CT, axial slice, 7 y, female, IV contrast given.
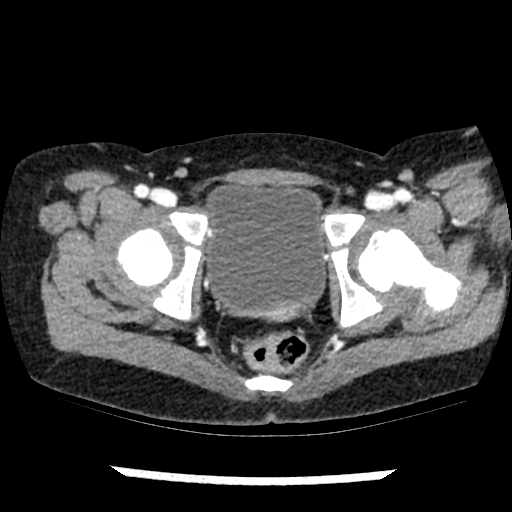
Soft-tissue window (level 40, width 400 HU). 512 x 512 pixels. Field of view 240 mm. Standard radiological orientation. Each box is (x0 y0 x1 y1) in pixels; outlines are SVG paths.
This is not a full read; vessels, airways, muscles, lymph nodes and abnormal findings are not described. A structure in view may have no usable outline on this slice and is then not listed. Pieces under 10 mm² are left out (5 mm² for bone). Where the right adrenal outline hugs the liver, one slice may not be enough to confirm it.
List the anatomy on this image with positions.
[{"structure": "right femoral head", "location": ["(117 229 172 285)"], "area": "about 5.2 cm² on this slice"},
{"structure": "urinary bladder", "location": ["outline M223 186L273 191L303 189L316 196L324 286L314 303L292 302L271 312H256L228 307L217 298L208 276L210 198L216 189Z"], "area": "about 28.9 cm² on this slice"},
{"structure": "rectum", "location": ["(243 329 309 375)"], "area": "about 5.1 cm² on this slice"},
{"structure": "uterus and cervix", "location": ["(271 305 302 321)"]},
{"structure": "left femoral head", "location": ["outline M391 229L403 232L431 267L447 272L459 282L450 307L441 310L431 307L426 301L424 286L399 284L394 280L388 290L381 291L365 280L359 268L361 254L375 232L386 233Z"], "area": "about 9.5 cm² on this slice"},
{"structure": "other bones", "location": ["outline M175 212L201 214L207 221V231L201 242L196 246L200 257L191 288L189 316L185 319L164 313L154 305L162 290L181 272L185 261V250L189 245L171 221L170 217Z", "(246 376 290 391)", "(324 214 363 246)", "outline M340 249H345L347 251V271L351 279L373 295L381 307L372 315L347 326L343 325L340 320L342 311V294L332 259V254Z"]},
{"structure": "outer skin contour", "location": ["outline M454 128L470 129L480 137L510 208V302L483 370L464 389L414 405L350 419L224 427L153 419L100 405L55 391L40 383L29 371L1 301L0 240L1 210L17 168L30 154L51 146L81 142H114L156 149L252 132L301 134L378 151L419 134Z"]}]